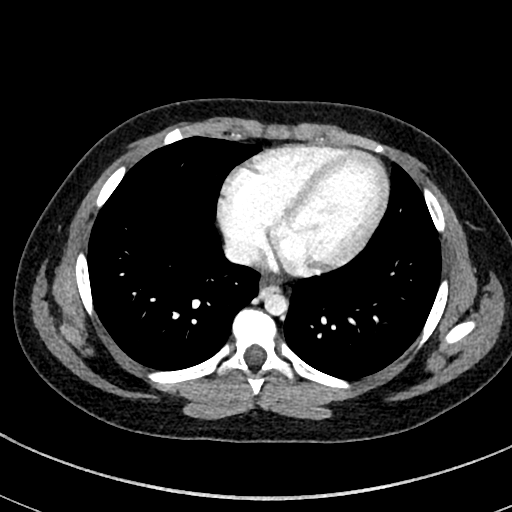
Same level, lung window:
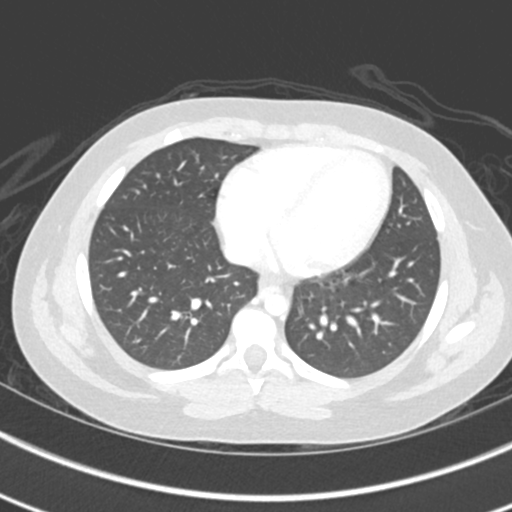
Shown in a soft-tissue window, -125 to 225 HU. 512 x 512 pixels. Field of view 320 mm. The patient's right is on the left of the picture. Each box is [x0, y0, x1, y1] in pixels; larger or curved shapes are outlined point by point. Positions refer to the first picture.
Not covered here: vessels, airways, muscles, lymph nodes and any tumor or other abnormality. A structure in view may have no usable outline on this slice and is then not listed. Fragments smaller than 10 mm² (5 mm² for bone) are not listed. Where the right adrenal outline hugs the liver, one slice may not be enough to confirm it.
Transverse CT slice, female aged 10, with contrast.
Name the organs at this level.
Right lung, heart, spinal canal, esophagus and left lung.
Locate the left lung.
Outline 395,166 411,179 421,193 437,233 441,259 437,290 419,332 390,363 360,377 337,377 307,363 288,344 284,323 290,311 292,293 301,280 321,278 350,263 369,246 388,211 392,169 with a hole 322,313 328,317 325,326 319,322 with a hole 373,313 381,321 389,323 376,327 371,318 with a hole 347,315 358,323 359,333 347,322; about 68.4 cm² on this slice.
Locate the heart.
Outline 294,142 338,143 366,150 383,162 389,182 385,210 360,251 336,267 305,277 291,277 229,260 216,216 222,185 235,167 267,148; about 73.2 cm² on this slice.
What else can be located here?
- Right lung: outline 197,136 251,144 258,148 234,165 223,178 211,222 225,259 258,274 257,292 233,316 227,338 210,357 180,369 159,369 131,357 102,322 92,296 88,247 100,211 130,170 155,150 with a hole 193,297 202,300 196,310 191,308 with a hole 173,309 182,315 176,320 171,319; about 105.9 cm² on this slice
- Spinal canal: outline 255,344 262,346 266,351 266,358 264,362 259,366 249,365 244,359 245,350 249,346
- Esophagus: outline 266,273 281,276 284,279 284,283 281,286 268,286 260,289 259,283 261,275; about 1.2 cm² on this slice
- Skeleton: outline 80,255 82,255 85,259 87,266 87,274 91,296 90,312 86,309 82,301 75,275 76,263; outline 120,168 124,169 121,179 109,196 100,205 98,205 97,199 103,185; outline 226,346 229,349 227,353 218,360 215,364 214,369 211,372 202,376 173,383 160,383 154,381 150,377 152,374 159,372 183,370 200,364 213,357; [165, 129, 181, 143]; outline 244,310 261,312 272,320 275,327 272,338 274,344 273,350 276,356 287,365 291,374 290,376 282,369 262,369 268,355 265,349 257,343 252,343 244,350 243,360 247,366 245,370 228,366 222,367 223,364 236,353 237,338 233,326 236,317; [248, 379, 263, 393]; outline 283,344 303,362 312,368 341,380 347,386 333,387 314,381 299,374 296,371 292,361 282,353; outline 444,282 447,285 447,296 443,311 431,333 424,341 421,342 424,335 424,327 428,319 428,316 432,309 438,291; outline 426,190 436,199 441,209 444,219 443,229 438,229 432,219 426,202; outline 466,322 473,323 473,327 471,330 458,340 449,342 446,339 446,336 451,330 456,326
- Outer skin contour: outline 199,98 351,104 394,116 437,141 463,168 510,231 510,361 470,397 417,427 384,437 341,443 235,443 155,437 101,421 54,390 26,357 13,319 16,273 32,229 72,169 110,131 152,108